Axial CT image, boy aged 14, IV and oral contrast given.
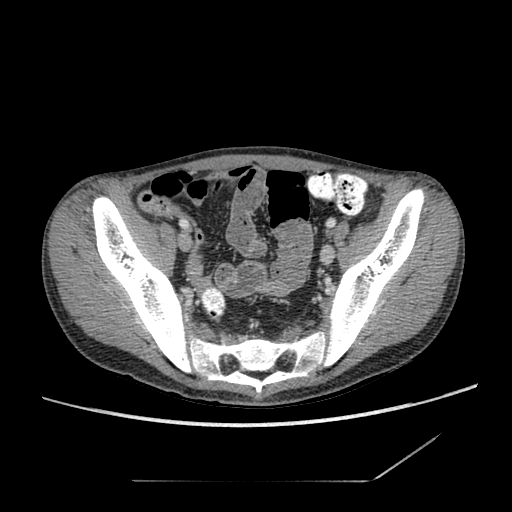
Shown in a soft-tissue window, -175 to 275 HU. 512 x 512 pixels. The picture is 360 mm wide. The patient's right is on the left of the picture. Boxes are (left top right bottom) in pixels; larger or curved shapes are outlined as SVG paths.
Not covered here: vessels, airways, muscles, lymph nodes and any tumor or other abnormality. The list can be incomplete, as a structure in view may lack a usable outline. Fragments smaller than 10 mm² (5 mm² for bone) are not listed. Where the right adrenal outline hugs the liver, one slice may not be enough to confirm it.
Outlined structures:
Small intestine: outline M243 164L305 174L310 202L312 254L304 283L282 297L254 293L232 298L214 285L204 287L196 295L185 272L194 242V226L188 219L170 214L177 204L182 212L197 220L203 233L197 253L202 261L201 274L204 277L210 276L226 261L238 267L245 258L225 240L235 180H225L199 206L194 205L183 192L175 197L158 195L150 189L149 181L170 170L212 173Z. Large intestine: (136 189 172 216); (200 287 225 321); (307 171 369 215). Skeleton: outline M100 197L113 203L136 247L171 284L181 309L190 371L179 368L158 347L152 335L143 327L127 292L103 262L97 248L93 217L94 201Z; outline M319 332H322L324 337L323 357L319 363L316 359H312L311 355H303L296 365L297 353L289 348L284 350L270 367L262 370L247 369L242 366L236 356L225 352L218 356V368L212 361L207 360L205 362L207 365L199 366L200 369L205 370L202 372L198 371L192 362L190 343L193 339L219 346L236 345L246 340L254 339L266 340L277 344H291Z; outline M309 368L311 369L307 372L306 375L295 376L283 379L278 382L267 383L263 385L261 387V390L258 392L256 388L252 385L238 384L219 379L212 380L208 379L207 375L211 373L228 376L237 371L241 374L261 382L277 371L290 373L294 370L297 372L305 371Z; outline M413 190H421L423 202L411 251L385 284L351 345L333 363L324 365L331 340L333 300L342 276L348 268L374 250L400 200Z. The outer skin contour is at outline M236 146L299 148L388 170L421 172L445 189L463 228V272L445 323L415 358L335 393L286 407L246 409L152 389L96 365L70 342L52 311L42 277L44 231L60 199L75 184L90 176Z.